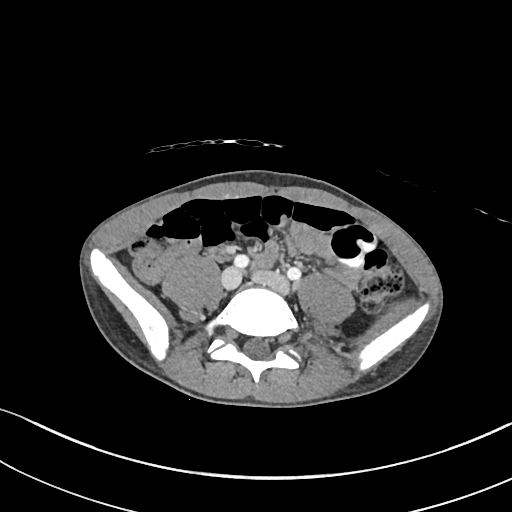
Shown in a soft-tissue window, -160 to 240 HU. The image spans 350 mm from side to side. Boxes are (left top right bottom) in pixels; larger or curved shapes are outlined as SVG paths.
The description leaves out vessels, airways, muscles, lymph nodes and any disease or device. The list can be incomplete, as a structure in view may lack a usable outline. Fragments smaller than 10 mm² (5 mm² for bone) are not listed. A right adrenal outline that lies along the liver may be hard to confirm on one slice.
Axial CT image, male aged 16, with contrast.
Structures:
Small intestine: outline M255 194H279L300 202L345 210L370 229L376 235L378 245L362 255L356 290L352 292L328 275L322 269L326 262L311 254L284 257L270 268L249 270L250 258L243 252L235 253L220 263L202 254L187 253L175 259L156 284H146L136 278L131 259L150 246L152 241L144 232L160 216L190 198H233Z
Large intestine: outline M142 235H145L149 239V244L135 255L131 256L127 251L128 245Z; (358 248 405 314)
Bones: outline M95 249L110 261L127 284L163 318L167 326L168 336V343L163 358L158 359L152 353L151 347L133 313L93 272L90 256Z; outline M216 339H220L223 341V343L216 348L217 349L231 344L238 352L242 353L254 361H271L275 358L276 354L281 351L295 361L298 366L296 368L268 367L260 373L258 380L255 381L251 372L240 363L230 360L214 359L211 356V353L208 351V349Z; outline M251 288L265 289L280 296L291 311L297 324L296 327L288 328L276 335L264 336L242 333L229 324L215 323L209 327L236 294Z; outline M426 304L428 307L423 319L408 337L375 363L364 369L360 367L362 361L360 355L367 345Z
Skin surface: outline M239 170L299 174L332 184L387 216L423 249L441 284V313L429 344L405 374L376 391L326 403L298 407L231 405L199 399L167 385L131 364L106 340L92 317L80 276V255L91 232L111 215L149 196L205 176Z